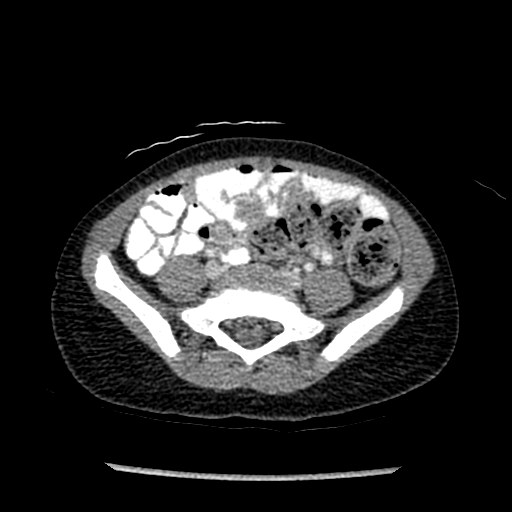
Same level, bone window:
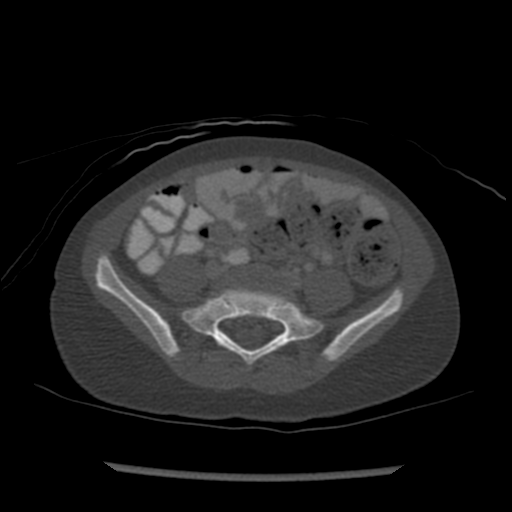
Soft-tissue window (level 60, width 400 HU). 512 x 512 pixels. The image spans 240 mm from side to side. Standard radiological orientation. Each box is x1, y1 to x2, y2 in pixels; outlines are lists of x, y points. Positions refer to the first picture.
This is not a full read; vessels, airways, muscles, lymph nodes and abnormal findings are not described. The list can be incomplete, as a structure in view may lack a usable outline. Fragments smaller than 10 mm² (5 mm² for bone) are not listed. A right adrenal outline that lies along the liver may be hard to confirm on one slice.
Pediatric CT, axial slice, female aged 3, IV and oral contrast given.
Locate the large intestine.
Outline [299, 199, 313, 201, 323, 208, 339, 202, 355, 203, 363, 217, 390, 222, 401, 244, 401, 258, 395, 274, 382, 284, 364, 285, 337, 266, 334, 255, 316, 240, 307, 245, 306, 259, 289, 269, 277, 270, 250, 264, 252, 253, 246, 245, 249, 229, 273, 220]; 18.8 cm².
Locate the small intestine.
Outline [278, 163, 333, 180, 362, 185, 381, 200, 388, 216, 368, 215, 350, 198, 321, 203, 311, 196, 301, 196, 288, 202, 274, 216, 246, 228, 244, 247, 248, 256, 242, 265, 230, 266, 215, 259, 179, 253, 169, 257, 155, 274, 149, 276, 141, 273, 126, 255, 123, 243, 128, 228, 143, 200, 159, 185, 240, 164, 264, 166]; x1=310 y1=243 x2=333 y2=266; 32.2 cm².
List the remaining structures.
- Bones: outline [103, 254, 107, 255, 121, 281, 136, 296, 158, 312, 167, 322, 179, 348, 175, 355, 169, 356, 161, 349, 143, 322, 122, 301, 109, 292, 98, 288, 94, 275, 97, 269, 97, 259]; outline [227, 289, 283, 296, 298, 307, 303, 315, 319, 321, 323, 327, 311, 337, 290, 341, 248, 364, 240, 355, 219, 345, 210, 335, 196, 331, 182, 319, 183, 311, 203, 305, 207, 299, 214, 298] with a hole [245, 315, 278, 321, 284, 326, 284, 330, 263, 346, 247, 350, 217, 327, 225, 318]; outline [396, 288, 402, 293, 402, 303, 396, 312, 369, 329, 336, 360, 329, 360, 322, 354, 324, 349, 349, 323, 376, 308]
- Skin surface: outline [233, 135, 300, 140, 343, 154, 387, 179, 424, 216, 447, 256, 459, 313, 453, 351, 433, 378, 412, 391, 370, 407, 332, 417, 293, 422, 200, 419, 141, 411, 104, 401, 75, 379, 58, 349, 51, 323, 56, 269, 73, 229, 99, 201, 163, 156, 195, 142]